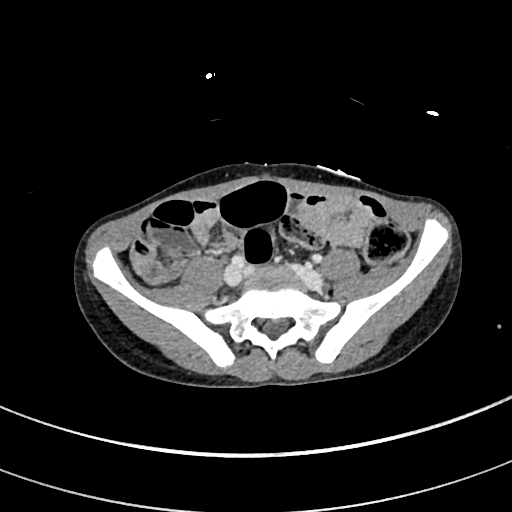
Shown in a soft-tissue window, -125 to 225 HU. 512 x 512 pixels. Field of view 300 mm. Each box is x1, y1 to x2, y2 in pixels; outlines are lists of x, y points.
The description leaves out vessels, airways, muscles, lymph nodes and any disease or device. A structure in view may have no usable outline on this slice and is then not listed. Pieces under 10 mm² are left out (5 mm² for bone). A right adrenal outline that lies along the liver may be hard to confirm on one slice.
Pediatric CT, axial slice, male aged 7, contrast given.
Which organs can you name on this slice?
Small intestine and large intestine.
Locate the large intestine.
Outline [259, 179, 277, 180, 286, 186, 287, 210, 323, 236, 325, 242, 320, 249, 308, 249, 285, 239, 279, 233, 279, 224, 272, 222, 264, 226, 273, 233, 274, 250, 271, 259, 263, 265, 251, 264, 243, 259, 240, 238, 222, 222, 218, 201, 227, 192]; outline [380, 220, 390, 220, 403, 226, 410, 236, 410, 241, 406, 251, 395, 261, 383, 265, 371, 265, 364, 258, 363, 246, 369, 226, 373, 222].
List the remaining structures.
Small intestine: outline [171, 198, 213, 200, 218, 218, 208, 230, 205, 246, 202, 247, 199, 243, 197, 253, 183, 254, 184, 267, 175, 278, 150, 284, 132, 266, 130, 249, 141, 221, 156, 205]; outline [225, 230, 232, 233, 238, 240, 237, 246, 232, 250, 226, 246, 214, 247, 211, 244, 212, 242, 221, 242, 223, 240, 222, 232]; outline [291, 190, 307, 195, 366, 194, 378, 199, 384, 205, 387, 216, 374, 219, 369, 223, 360, 246, 333, 243, 319, 229, 290, 211, 289, 193]
Bones: outline [106, 247, 126, 281, 140, 295, 158, 305, 182, 309, 194, 314, 206, 327, 222, 338, 234, 357, 233, 361, 229, 365, 217, 365, 201, 346, 178, 328, 96, 277, 93, 268, 94, 260, 97, 253]; outline [282, 289, 297, 290, 319, 302, 334, 302, 338, 304, 339, 311, 334, 317, 321, 323, 311, 339, 299, 337, 294, 343, 279, 348, 273, 358, 261, 345, 247, 338, 236, 341, 230, 334, 230, 321, 214, 323, 206, 318, 208, 311, 228, 306, 250, 290, 277, 292] with a hole [256, 316, 291, 316, 296, 324, 287, 333, 272, 341, 250, 325, 250, 321]; outline [427, 220, 435, 220, 446, 230, 447, 237, 441, 247, 410, 282, 361, 325, 332, 361, 328, 363, 319, 361, 316, 357, 316, 351, 326, 334, 340, 320, 347, 305, 380, 292, 404, 274, 418, 250]
Skin surface: outline [238, 163, 324, 166, 350, 174, 382, 190, 422, 196, 442, 205, 457, 227, 462, 259, 457, 293, 440, 326, 414, 351, 389, 367, 364, 375, 302, 385, 196, 387, 155, 379, 121, 362, 96, 336, 78, 305, 73, 268, 80, 239, 91, 225, 112, 212, 154, 196, 192, 175]